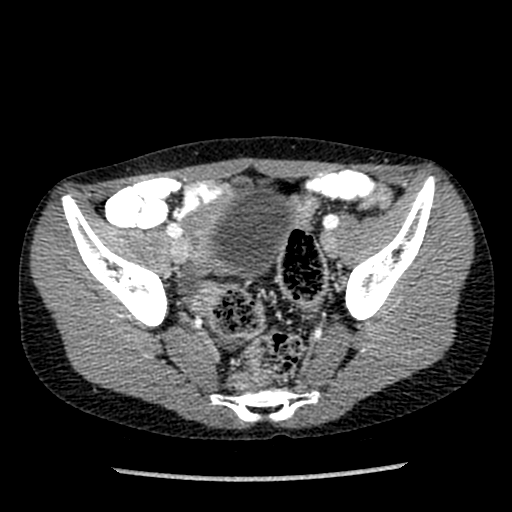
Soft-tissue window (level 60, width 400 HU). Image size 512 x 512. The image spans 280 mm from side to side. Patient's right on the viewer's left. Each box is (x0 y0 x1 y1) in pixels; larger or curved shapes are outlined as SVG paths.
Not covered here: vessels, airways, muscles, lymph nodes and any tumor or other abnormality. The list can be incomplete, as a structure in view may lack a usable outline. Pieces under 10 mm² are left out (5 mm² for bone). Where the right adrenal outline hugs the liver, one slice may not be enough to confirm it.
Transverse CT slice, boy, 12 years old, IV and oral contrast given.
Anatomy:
- Small intestine: outline M160 176L174 178L181 182L182 187L195 180H223L235 176L268 178L271 184L268 187H248L226 198L207 228L200 247L201 257L209 272L185 283L182 274L189 259L188 247L182 227L174 217L182 205L181 187L164 197L167 216L150 228L116 227L109 222L104 210L107 200L118 191L141 180Z; (304 168 372 201)
- Large intestine: outline M201 281L232 283L257 290L267 327L273 331L294 333L303 343L301 361L291 377L281 379L264 371L250 370L245 362L244 345L226 348L220 343L209 322L189 306L190 294Z; outline M294 194L315 195L320 199L319 206L311 219V230L325 260L327 284L320 304L309 313L301 311L287 299L280 287L277 272L280 249L298 217L290 199Z; (359 181 393 209)
- Urinary bladder: outline M250 190H268L288 200L295 215L293 224L260 275L244 276L218 271L205 259L204 241L227 202L236 194Z
- Rectum: (227 372 272 391)
- Skeleton: outline M66 195L74 201L93 232L110 251L151 270L158 276L166 297V311L160 323L150 326L141 322L89 270L80 255L65 216L62 198Z; outline M277 390L287 391L298 395L308 394L315 391L319 395L315 404L304 403L298 406L289 417L278 420L271 418L270 415L280 411L284 406L282 403L273 406L246 405L245 407L249 412L259 416L253 421H245L241 419L226 405L222 406L212 403L210 397L213 394L231 395L236 397L242 396L246 393L256 394L261 391Z; outline M430 176L434 183L432 206L418 252L379 309L365 319L354 317L345 299L350 274L356 266L380 251L397 235L417 194Z
- Outer skin contour: outline M268 135L319 138L419 156L438 163L456 178L477 212L494 272L493 332L488 352L477 372L440 401L379 425L318 438L248 442L179 439L131 429L84 413L49 391L34 373L24 353L18 313V267L22 241L42 197L67 176L165 147L212 138Z